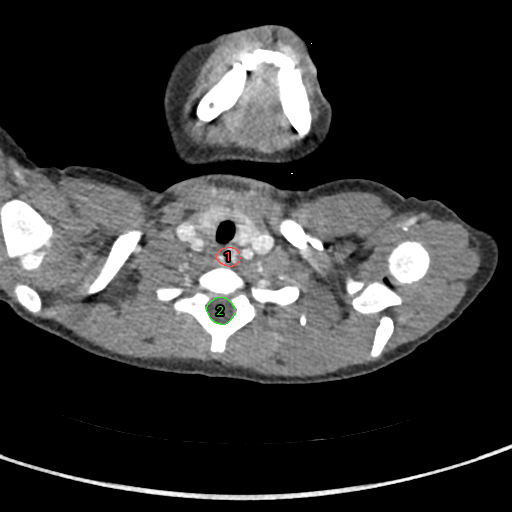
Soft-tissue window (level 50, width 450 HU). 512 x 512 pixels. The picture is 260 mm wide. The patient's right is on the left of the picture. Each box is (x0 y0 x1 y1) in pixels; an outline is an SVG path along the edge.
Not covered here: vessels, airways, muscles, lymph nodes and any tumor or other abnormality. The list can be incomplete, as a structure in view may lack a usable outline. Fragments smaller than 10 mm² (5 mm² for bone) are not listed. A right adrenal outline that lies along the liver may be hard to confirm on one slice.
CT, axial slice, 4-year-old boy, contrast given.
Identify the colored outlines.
1: esophagus
2: spinal canal
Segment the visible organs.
- Spinal canal: (206 297 235 324)
- Esophagus: (216 247 240 266)
- Skeleton: (0 200 51 269); (16 286 39 311); outline M132 231H136L139 234V238L135 249L129 254L112 278L101 289L91 292L90 287L100 274L114 243L122 235Z; (158 288 179 299); outline M196 294H204L207 297L208 299L205 309L210 319L217 324L227 323L234 316L236 308L232 301L239 295L245 296L253 307V317L227 338L225 347L222 351H213L211 348L212 338L210 334L191 314L179 311L175 307V304L178 301L190 298Z; outline M258 48L276 52L286 48L294 56L307 95L311 117L309 128L304 134L298 132L284 113L276 84L278 68L267 62L262 63L258 70L246 72L243 91L232 106L210 120L206 121L199 117L200 101L232 68L235 56L245 49L251 51Z; (200 268 242 293); (252 286 297 305); outline M286 220H291L298 224L308 236L320 242L321 248L317 249L309 243L305 251H302L291 243L284 236L280 229L281 224Z; (348 281 400 313); outline M383 318H388L392 322L393 330L380 352L377 355H374L372 353L374 337L376 330Z; (389 242 429 283)
- Outer skin contour: outline M1 129L41 164L100 168L131 178L160 193L177 181L207 174L254 178L277 189L294 191H305L335 180H369L407 196L439 202L484 232L496 248L495 268L478 295L445 328L400 359L355 377L318 383L276 384L135 367L86 351L33 325L1 303Z; outline M259 24L284 26L295 33L307 48L330 109L327 135L317 150L292 163L226 159L190 164L174 146L166 122L164 97L172 69L191 47L221 34Z